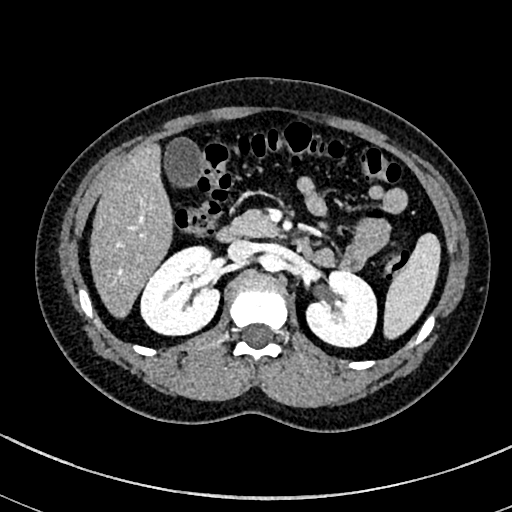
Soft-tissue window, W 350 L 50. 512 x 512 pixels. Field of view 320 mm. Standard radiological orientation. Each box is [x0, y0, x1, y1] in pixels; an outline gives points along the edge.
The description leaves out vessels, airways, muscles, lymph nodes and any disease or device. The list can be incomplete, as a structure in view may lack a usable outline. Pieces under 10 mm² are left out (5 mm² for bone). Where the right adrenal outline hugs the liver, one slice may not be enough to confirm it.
CT, axial slice, female aged 10, contrast given.
Outlined structures:
| Structure | Location |
|---|---|
| Liver | outline 152,143 160,147 159,179 172,209 172,238 127,314 117,319 103,303 92,277 90,231 109,179 133,154 |
| Right kidney | outline 194,245 205,246 212,256 206,269 193,279 191,293 183,308 191,305 199,290 212,287 219,291 217,309 209,322 197,331 184,335 159,333 142,318 142,292 168,258 |
| Gallbladder | outline 179,136 185,136 191,139 198,147 201,155 201,170 199,176 195,183 187,188 175,186 169,180 164,169 164,155 166,147 172,139 |
| Large intestine | outline 297,119 309,123 313,132 327,141 335,137 341,139 346,147 344,158 338,161 304,153 301,165 294,167 289,162 285,147 261,159 251,153 246,157 238,156 232,151 226,168 233,173 235,181 213,237 200,239 177,229 174,221 176,210 185,205 198,207 204,199 196,184 203,168 202,149 206,143 222,140 232,146 238,135 270,127 280,128; outline 368,146 375,146 379,148 388,161 397,161 402,165 404,170 401,178 397,183 390,184 378,178 374,178 371,183 367,183 364,180 360,170 359,155 363,149; outline 397,249 408,249 410,251 410,256 407,263 397,275 391,281 386,282 379,275 379,267 384,256 387,253 |
| Duodenum | outline 228,223 241,237 229,242 219,241 216,237 216,233 224,225; outline 293,233 304,233 309,236 313,247 313,255 311,259 307,259 304,256 302,248 299,245 294,245 287,241 287,236 |
| Pancreas | outline 252,208 257,208 262,211 273,223 281,229 284,237 258,238 248,237 240,234 232,225 232,219 240,215 244,211 |
| Spinal canal | outline 251,323 263,323 270,328 271,339 264,347 251,347 245,342 243,338 243,330 245,326 |
| Small intestine | outline 304,175 307,175 311,178 317,194 326,203 328,210 325,215 313,215 307,208 304,196 296,186 296,180 300,176; outline 374,184 378,184 386,190 399,187 405,190 408,195 407,205 400,213 394,214 387,211 384,213 384,218 391,224 391,233 387,243 368,258 359,271 335,267 322,268 313,264 315,251 323,246 331,249 337,261 341,259 345,247 352,240 363,211 383,203 380,198 374,200 368,196 368,189 |
| Left kidney | outline 335,270 351,272 359,276 368,283 375,295 377,308 375,328 370,338 358,346 341,347 322,340 312,332 305,318 305,310 312,302 324,301 332,307 334,305 338,297 329,287 329,274 |
| Spleen | outline 427,232 432,232 437,236 441,247 439,273 432,294 418,319 404,333 395,339 386,339 383,319 388,290 409,262 419,237 |
| Bones | [80, 291, 91, 314]; [135, 346, 154, 355]; outline 250,290 258,290 262,292 273,291 282,298 286,310 286,316 285,320 278,328 274,329 266,323 259,321 243,326 236,324 230,312 232,305 241,292; outline 241,342 244,342 251,348 257,350 264,348 269,344 275,344 278,346 279,351 275,356 262,355 257,358 248,353 236,355 234,351 237,345; [351, 362, 371, 369]; [417, 318, 433, 341] |
| Skin surface | outline 250,76 316,82 390,110 419,129 448,156 471,186 481,206 489,238 490,270 487,298 475,335 462,357 435,386 404,410 379,423 349,431 323,433 297,429 253,414 203,424 151,419 116,403 88,382 65,357 43,317 34,274 36,238 46,203 68,167 104,132 141,108 205,84 |